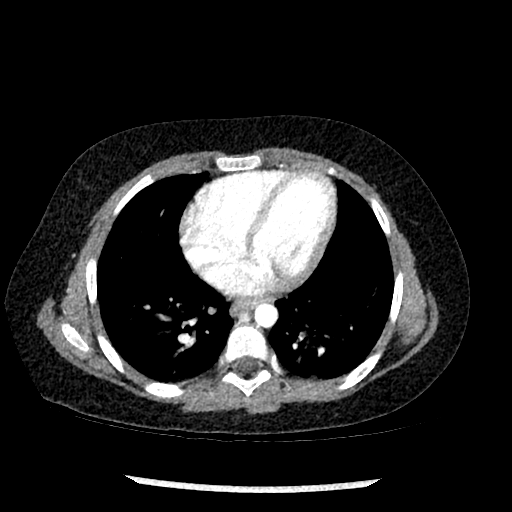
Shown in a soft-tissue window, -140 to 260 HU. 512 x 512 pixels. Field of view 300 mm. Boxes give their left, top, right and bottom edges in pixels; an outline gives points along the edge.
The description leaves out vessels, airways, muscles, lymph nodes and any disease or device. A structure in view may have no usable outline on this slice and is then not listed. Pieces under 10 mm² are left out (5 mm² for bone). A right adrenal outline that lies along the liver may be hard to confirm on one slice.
Axial CT image, girl aged 8, with intravenous contrast.
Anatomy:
- Right lung: outline (182, 174) (204, 174) (206, 177) (193, 189) (179, 216) (177, 243) (181, 255) (191, 272) (221, 300) (216, 305) (206, 306) (203, 303) (201, 309) (208, 316) (226, 310) (232, 323) (221, 350) (206, 369) (179, 373) (173, 367) (166, 376) (150, 375) (136, 368) (116, 348) (106, 330) (98, 298) (98, 263) (124, 207) (145, 188) with a hole (170, 294) (175, 301) (184, 304) (180, 307) (185, 311) (170, 324) (152, 320) (150, 313) (139, 307) (146, 300) (153, 310) (162, 311) (167, 307) (166, 298) with a hole (195, 314) (200, 318) (196, 325) (198, 343) (182, 352) (171, 365) (171, 359) (165, 356) (175, 350) (173, 341) (178, 325) (184, 317) with a hole (168, 327) (174, 328) (173, 334) (156, 336) (152, 333)
- Heart: outline (274, 168) (312, 170) (331, 179) (336, 192) (336, 214) (329, 241) (310, 274) (292, 289) (258, 297) (224, 297) (188, 264) (180, 242) (180, 220) (194, 193) (205, 183) (236, 172)
- Esophagus: left=230, top=299, right=256, bottom=318
- Left lung: outline (340, 181) (363, 199) (383, 233) (393, 278) (391, 302) (375, 342) (364, 357) (346, 371) (301, 371) (303, 350) (314, 352) (320, 361) (325, 362) (328, 349) (316, 340) (315, 333) (309, 333) (310, 326) (305, 322) (291, 342) (291, 349) (297, 356) (294, 360) (296, 371) (293, 371) (280, 360) (270, 342) (270, 333) (280, 319) (277, 302) (288, 299) (314, 273) (324, 256) (338, 223) with a hole (320, 322) (325, 331) (340, 335) (346, 341) (328, 341) (318, 330) (313, 333) (311, 330)
- Bones: outline (63, 324) (68, 324) (78, 333) (87, 345) (88, 349) (86, 351) (72, 344) (66, 338) (62, 331); left=85, top=260, right=96, bottom=302; outline (99, 336) (102, 336) (113, 348) (120, 359) (123, 371) (117, 369) (106, 357) (100, 346) (98, 339); outline (147, 175) (150, 176) (152, 181) (137, 191) (115, 213) (114, 210) (120, 200) (133, 186); left=146, top=383, right=182, bottom=397; left=217, top=156, right=259, bottom=170; outline (263, 370) (266, 370) (269, 373) (270, 377) (254, 388) (248, 396) (237, 386) (232, 383) (223, 381) (224, 376) (230, 372) (243, 380) (252, 380); left=225, top=326, right=266, bottom=361; left=271, top=356, right=279, bottom=371; outline (376, 354) (379, 354) (379, 356) (374, 366) (359, 381) (350, 387) (340, 389) (339, 387) (351, 372) (368, 358); outline (373, 199) (379, 204) (388, 219) (389, 233) (386, 233) (384, 231) (374, 212) (372, 207); outline (400, 273) (402, 275) (403, 282) (402, 300) (397, 316) (393, 321) (390, 314) (392, 307) (392, 299) (396, 278)
- Skin surface: outline (270, 115) (327, 118) (360, 128) (399, 153) (426, 184) (455, 236) (469, 285) (465, 330) (447, 366) (419, 395) (386, 415) (347, 427) (290, 435) (212, 435) (145, 429) (83, 415) (46, 398) (24, 363) (10, 325) (5, 296) (16, 264) (67, 170) (91, 146) (130, 128) (176, 120)